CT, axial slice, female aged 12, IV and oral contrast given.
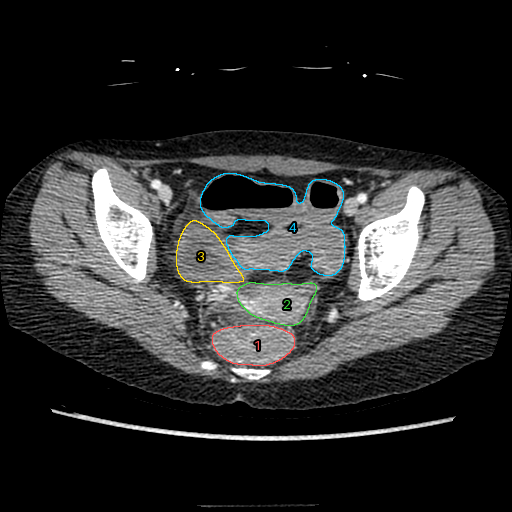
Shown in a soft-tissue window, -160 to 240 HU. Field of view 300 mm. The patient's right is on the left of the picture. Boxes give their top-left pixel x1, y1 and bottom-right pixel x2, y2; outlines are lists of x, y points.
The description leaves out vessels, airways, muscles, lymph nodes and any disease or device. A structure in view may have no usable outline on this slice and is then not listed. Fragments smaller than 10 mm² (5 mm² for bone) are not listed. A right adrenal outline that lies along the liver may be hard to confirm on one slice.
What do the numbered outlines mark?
1: rectum
2: uterus with cervix
3: bladder
4: large bowel
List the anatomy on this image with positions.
[{"structure": "large bowel", "location": ["outline [223, 173, 236, 173, 259, 182, 289, 186, 299, 203, 312, 180, 326, 179, 339, 185, 343, 199, 331, 223, 344, 234, 341, 268, 332, 275, 319, 274, 311, 268, 312, 255, 305, 250, 283, 271, 242, 268, 228, 249, 226, 238, 229, 235, 258, 235, 268, 229, 268, 224, 264, 220, 238, 219, 231, 226, 221, 227, 204, 214, 200, 207, 202, 191, 211, 179]"], "area": "area 35.4 cm²"},
{"structure": "bladder", "location": ["outline [192, 220, 202, 223, 216, 234, 241, 273, 243, 281, 191, 282, 180, 276, 176, 266, 178, 240, 185, 226]"], "area": "area 10.0 cm²"},
{"structure": "rectum", "location": ["outline [240, 325, 269, 325, 281, 328, 293, 335, 294, 346, 284, 357, 266, 365, 232, 363, 217, 353, 212, 344, 212, 335, 220, 329]"], "area": "area 9.5 cm²"},
{"structure": "uterus with cervix", "location": ["outline [249, 282, 264, 284, 301, 284, 311, 282, 316, 285, 316, 291, 303, 319, 294, 325, 284, 325, 256, 317, 240, 304, 236, 292, 240, 286]"], "area": "area 9.2 cm²"},
{"structure": "bone", "location": ["outline [99, 169, 107, 171, 117, 197, 143, 214, 152, 228, 146, 272, 139, 281, 136, 281, 117, 263, 101, 238, 96, 221, 92, 187, 92, 179]", "x1=202 y1=362 x2=214 y2=369", "x1=233 y1=368 x2=269 y2=379", "outline [412, 186, 423, 194, 423, 204, 416, 225, 418, 229, 416, 248, 410, 264, 403, 277, 388, 292, 363, 300, 359, 297, 358, 291, 362, 279, 358, 253, 360, 234, 372, 222, 400, 212, 406, 204]"]},
{"structure": "body surface (skin)", "location": ["outline [214, 130, 305, 132, 390, 149, 436, 154, 460, 164, 490, 186, 510, 211, 511, 271, 510, 299, 489, 354, 411, 393, 327, 409, 270, 411, 239, 403, 196, 405, 141, 391, 53, 351, 12, 323, 1, 299, 1, 211, 12, 189, 29, 170, 55, 150, 82, 140, 121, 138, 157, 141]"]}]